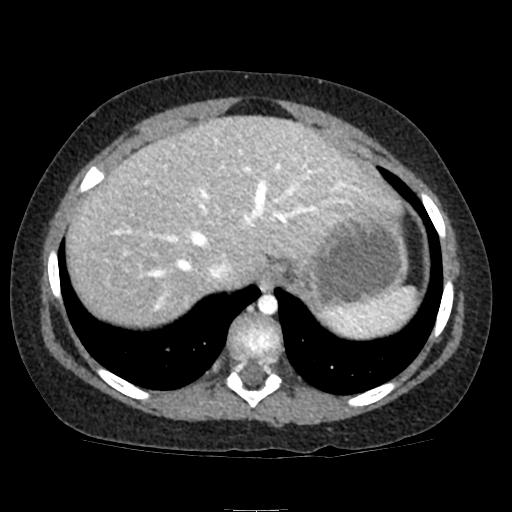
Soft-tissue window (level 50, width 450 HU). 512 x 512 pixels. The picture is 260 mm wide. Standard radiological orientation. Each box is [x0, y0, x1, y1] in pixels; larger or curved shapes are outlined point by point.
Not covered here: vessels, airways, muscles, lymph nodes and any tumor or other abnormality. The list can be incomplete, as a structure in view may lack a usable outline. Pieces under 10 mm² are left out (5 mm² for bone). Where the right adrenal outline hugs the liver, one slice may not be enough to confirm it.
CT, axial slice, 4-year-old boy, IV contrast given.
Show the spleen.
Outline 407,285 413,286 417,290 417,305 412,315 401,326 390,332 367,338 346,337 329,328 318,316 319,313 331,308 344,308 369,302.
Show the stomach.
Outline 360,208 379,210 396,222 407,253 405,274 395,287 381,295 352,305 319,310 312,298 309,279 300,267 301,262 314,240 329,224 342,214.
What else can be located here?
- Vertebral canal: [242, 362, 264, 385]
- Right lung: outline 61,255 69,285 85,311 106,326 129,332 171,330 184,323 203,303 241,294 252,288 259,293 230,321 221,350 198,377 173,389 154,389 111,371 95,359 80,340 62,294
- Left lung: outline 386,174 398,178 413,193 435,231 441,257 439,305 421,348 398,373 362,391 331,393 307,381 290,362 276,293 286,292 296,298 320,328 345,342 383,340 399,334 410,324 418,315 430,287 430,240 420,212 385,177
- Esophagus: [260, 261, 286, 287]
- Liver: outline 240,116 278,118 305,127 395,198 402,209 401,217 397,219 374,207 348,209 333,218 313,238 298,262 268,257 263,269 251,281 207,293 159,325 136,327 98,317 78,295 67,262 70,226 80,204 121,163 142,148 211,120
- Bone: [48, 252, 59, 296]; [80, 166, 103, 191]; outline 100,370 105,370 121,378 136,388 145,392 147,394 147,397 141,399 131,397 129,395 122,393 103,379 99,373; outline 233,372 241,380 242,388 248,391 261,390 265,386 266,380 271,374 276,375 281,381 276,389 260,399 252,407 244,398 227,384 227,379; [241, 327, 277, 353]; outline 385,384 392,384 393,387 389,392 378,400 365,405 352,405 349,403 349,401 352,398; outline 423,194 426,195 434,203 442,217 445,227 445,234 443,236 441,236 436,229 426,210 422,200; outline 448,282 451,284 452,287 451,309 445,325 442,330 436,335 435,328 437,316 444,288
- Body surface (skin): outline 197,70 296,74 348,86 381,100 404,115 424,134 442,159 471,212 483,242 491,279 491,318 483,354 469,387 457,405 428,430 369,451 327,449 309,454 174,451 114,443 85,435 66,424 38,389 18,348 10,312 14,244 32,194 62,145 96,108 144,82